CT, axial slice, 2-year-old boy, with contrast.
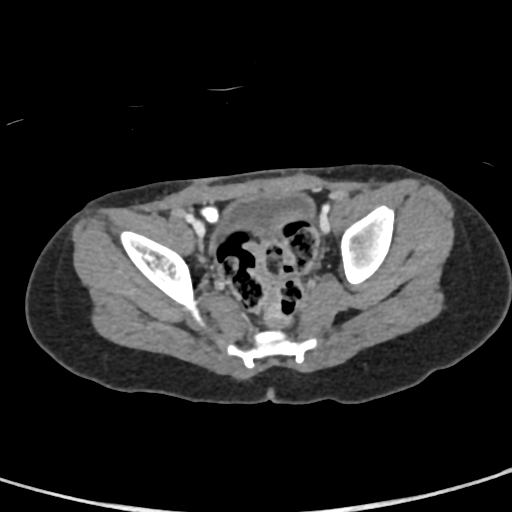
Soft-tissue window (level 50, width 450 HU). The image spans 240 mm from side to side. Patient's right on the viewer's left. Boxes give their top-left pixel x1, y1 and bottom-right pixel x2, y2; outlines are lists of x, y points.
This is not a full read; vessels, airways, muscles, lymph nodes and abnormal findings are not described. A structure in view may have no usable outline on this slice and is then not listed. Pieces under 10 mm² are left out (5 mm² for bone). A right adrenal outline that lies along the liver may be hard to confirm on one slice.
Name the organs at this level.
Small intestine, large intestine, urinary bladder and rectum.
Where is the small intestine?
At x1=199 y1=204 x2=218 y2=224.
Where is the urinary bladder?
Outline [279, 194, 298, 194, 305, 197, 312, 207, 311, 215, 286, 217, 276, 225, 271, 233, 261, 227, 250, 224, 240, 224, 226, 231, 222, 230, 222, 215, 227, 208, 236, 202, 251, 196]; about 5.3 cm² on this slice.
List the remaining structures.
- Large intestine: outline [292, 217, 310, 220, 319, 232, 319, 246, 313, 264, 303, 276, 290, 274, 269, 281, 259, 314, 250, 315, 231, 293, 209, 256, 212, 233, 218, 225, 222, 232, 246, 225, 272, 234, 280, 222]; about 14.5 cm² on this slice
- Rectum: outline [292, 275, 300, 277, 307, 289, 304, 300, 296, 312, 295, 323, 292, 327, 286, 329, 268, 327, 262, 321, 262, 311, 267, 297, 268, 284, 274, 280]; about 4.0 cm² on this slice
- Skeleton: outline [125, 232, 132, 232, 152, 240, 173, 251, 182, 259, 189, 272, 197, 316, 159, 288, 136, 266, 122, 242, 122, 235]; outline [264, 332, 279, 332, 287, 341, 296, 344, 308, 340, 313, 340, 315, 344, 305, 351, 303, 354, 303, 359, 301, 361, 298, 361, 292, 355, 284, 353, 273, 353, 255, 358, 250, 367, 247, 366, 239, 356, 229, 352, 228, 349, 231, 346, 243, 352, 253, 350, 258, 344, 256, 337]; outline [381, 206, 390, 209, 393, 213, 393, 226, 387, 252, 378, 267, 368, 277, 358, 283, 352, 283, 348, 280, 344, 270, 342, 238, 353, 224]
- Outer skin contour: outline [342, 164, 391, 164, 437, 180, 479, 211, 510, 254, 510, 315, 466, 357, 406, 389, 359, 403, 330, 400, 297, 404, 202, 403, 158, 393, 134, 393, 106, 387, 63, 367, 32, 335, 26, 319, 26, 290, 34, 265, 48, 241, 93, 200, 118, 190, 166, 180]